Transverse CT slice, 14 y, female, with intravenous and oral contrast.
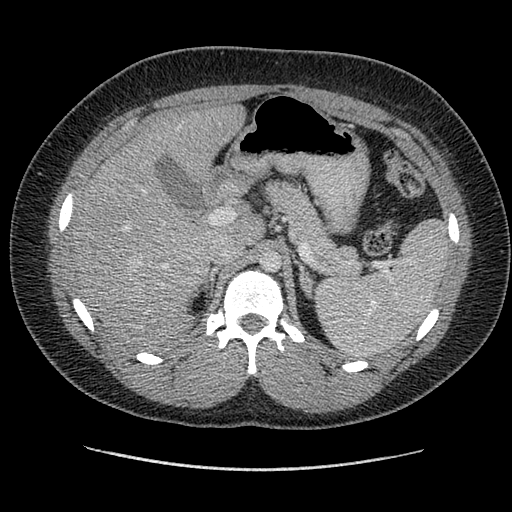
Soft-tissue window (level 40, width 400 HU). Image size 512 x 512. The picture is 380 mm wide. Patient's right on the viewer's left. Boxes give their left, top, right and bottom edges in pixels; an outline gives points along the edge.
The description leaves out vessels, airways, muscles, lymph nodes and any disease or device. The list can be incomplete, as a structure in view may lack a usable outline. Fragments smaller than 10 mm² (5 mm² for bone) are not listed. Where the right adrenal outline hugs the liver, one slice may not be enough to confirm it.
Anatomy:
Spinal canal: left=242, top=314, right=263, bottom=332. Liver at outline (202, 102) (244, 105) (245, 119) (229, 142) (218, 149) (199, 187) (167, 156) (156, 160) (153, 177) (185, 214) (211, 226) (242, 219) (260, 220) (263, 232) (259, 240) (208, 269) (189, 302) (187, 315) (194, 321) (186, 338) (171, 349) (148, 352) (112, 335) (86, 307) (71, 251) (72, 218) (88, 176) (123, 137) (157, 112). Gallbladder: outline (163, 157) (167, 157) (172, 160) (190, 177) (195, 184) (201, 199) (200, 207) (196, 211) (186, 211) (180, 208) (174, 202) (161, 182) (156, 171) (156, 164) (157, 161). Spleen at outline (427, 218) (441, 220) (445, 235) (445, 258) (439, 285) (428, 311) (404, 337) (381, 353) (355, 355) (340, 351) (318, 318) (314, 302) (316, 284) (324, 276) (354, 281) (371, 274) (380, 264) (393, 259) (414, 227). Stomach: outline (280, 93) (296, 96) (320, 109) (353, 133) (365, 151) (369, 180) (357, 220) (348, 231) (337, 232) (329, 226) (302, 174) (282, 172) (272, 164) (259, 172) (246, 174) (235, 171) (228, 162) (233, 143) (253, 123) (256, 107) (269, 96). Pancreas: outline (271, 180) (295, 185) (306, 194) (330, 242) (336, 246) (348, 245) (357, 252) (361, 266) (355, 274) (326, 275) (312, 268) (300, 257) (289, 240) (284, 216) (271, 205) (263, 192) (263, 186). The duodenum is at left=203, top=167, right=253, bottom=204. Large intestine at left=362, top=222, right=395, bottom=255; left=386, top=151, right=425, bottom=199. The left adrenal gland is at left=298, top=270, right=313, bottom=299. The skeleton is at left=59, top=195, right=72, bottom=229; outline (75, 299) (78, 299) (83, 304) (90, 315) (93, 324) (92, 330) (84, 323) (75, 310) (73, 303); left=137, top=352, right=161, bottom=364; outline (249, 271) (265, 274) (278, 286) (282, 308) (277, 316) (274, 331) (284, 335) (281, 340) (282, 350) (278, 348) (274, 339) (267, 336) (258, 341) (255, 350) (256, 370) (254, 373) (248, 372) (248, 350) (241, 338) (230, 338) (222, 348) (218, 347) (217, 333) (226, 328) (224, 322) (211, 334) (206, 334) (209, 316) (219, 312) (225, 315) (224, 299) (230, 283) (240, 274) with a hole (248, 312) (262, 315) (269, 320) (269, 324) (254, 335) (246, 333) (236, 322) (238, 317); outline (282, 322) (285, 322) (288, 325) (292, 325) (299, 330) (304, 338) (303, 341) (294, 341) (284, 329); left=343, top=360, right=367, bottom=372; outline (434, 309) (438, 312) (437, 319) (429, 330) (421, 338) (417, 339) (417, 331) (430, 311); left=448, top=214, right=459, bottom=241. The outer skin contour is at outline (199, 46) (323, 50) (391, 64) (432, 87) (458, 114) (477, 141) (497, 184) (510, 224) (510, 283) (499, 316) (483, 344) (455, 373) (415, 402) (372, 421) (322, 431) (190, 427) (138, 417) (90, 397) (58, 372) (32, 338) (18, 309) (10, 276) (12, 211) (30, 161) (53, 128) (101, 83) (144, 58).